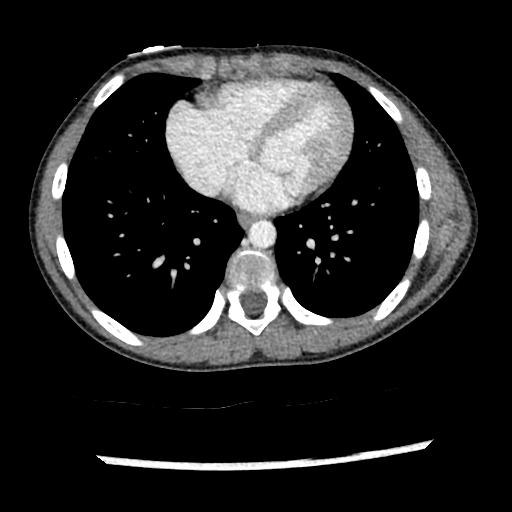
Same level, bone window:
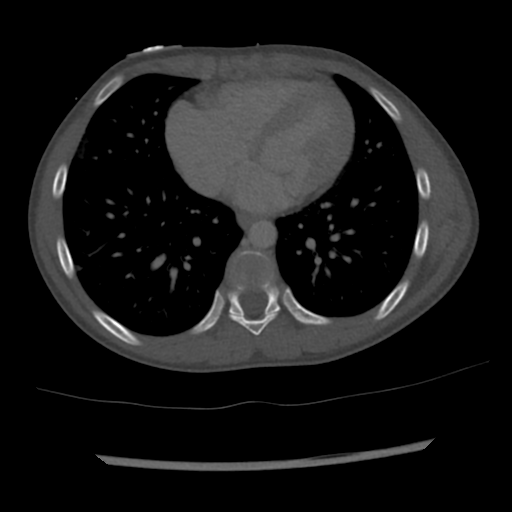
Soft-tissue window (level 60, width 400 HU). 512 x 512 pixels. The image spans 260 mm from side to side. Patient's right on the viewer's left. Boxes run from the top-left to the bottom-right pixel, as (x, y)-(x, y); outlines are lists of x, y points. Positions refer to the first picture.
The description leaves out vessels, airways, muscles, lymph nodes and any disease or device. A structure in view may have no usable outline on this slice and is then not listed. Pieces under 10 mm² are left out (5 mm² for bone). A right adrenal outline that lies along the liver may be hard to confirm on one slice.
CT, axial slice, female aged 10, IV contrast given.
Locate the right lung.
Outline (143, 74) (166, 74) (197, 81) (167, 110) (163, 129) (165, 147) (173, 168) (187, 186) (197, 194) (230, 208) (243, 232) (225, 262) (223, 277) (213, 292) (206, 313) (188, 329) (171, 335) (139, 333) (100, 308) (78, 278) (76, 273) (81, 268) (74, 263) (64, 235) (62, 198) (70, 164) (86, 127) (98, 108) (119, 88) with a hole (163, 253) (166, 260) (152, 270) (149, 265) (152, 261) (159, 261) with a hole (171, 267) (178, 269) (176, 283) (171, 291) (169, 289) (169, 269).
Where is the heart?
Outline (286, 71) (305, 71) (324, 77) (339, 89) (350, 108) (353, 122) (351, 148) (333, 181) (309, 202) (276, 216) (235, 209) (191, 187) (176, 168) (166, 140) (166, 123) (175, 103) (192, 89) (217, 78).
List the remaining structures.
Esophagus: (237, 211)-(259, 229)
Vertebral canal: (243, 294)-(263, 314)
Left lung: outline (334, 75) (344, 76) (362, 88) (392, 120) (411, 164) (417, 189) (417, 226) (403, 274) (378, 303) (362, 313) (342, 316) (321, 315) (306, 308) (283, 279) (276, 260) (276, 220) (300, 211) (329, 190) (354, 148) (356, 123) (352, 106) (334, 80) with a hole (308, 237) (316, 241) (315, 252) (305, 246) with a hole (316, 253) (321, 257) (322, 263) (316, 274) (316, 279) (312, 283) (311, 273) (315, 267) (313, 257)
Bone: (52, 164)-(66, 198); outline (58, 237) (62, 238) (65, 242) (71, 257) (73, 264) (73, 275) (70, 278) (64, 272) (59, 262) (56, 250) (56, 241); outline (93, 310) (99, 311) (116, 321) (134, 335) (141, 343) (139, 345) (133, 345) (117, 338) (98, 322) (92, 313); (94, 76)-(122, 106); outline (217, 291) (219, 291) (223, 297) (224, 303) (216, 322) (210, 328) (204, 331) (199, 333) (192, 333) (191, 331) (206, 316) (211, 309); outline (271, 274) (273, 275) (270, 282) (279, 291) (277, 303) (280, 309) (276, 316) (257, 335) (255, 335) (241, 324) (230, 318) (229, 309) (231, 304) (227, 294) (235, 290) (237, 284) (244, 286) (244, 288) (238, 295) (239, 303) (244, 312) (244, 317) (250, 320) (261, 319) (264, 316) (264, 310) (268, 302) (267, 294) (261, 287) (261, 284) (263, 283) (263, 279) (267, 278); (240, 249)-(267, 259); outline (286, 288) (289, 289) (293, 298) (303, 308) (318, 316) (328, 319) (330, 322) (326, 324) (317, 325) (306, 324) (296, 319) (282, 300) (282, 296); outline (371, 87) (375, 88) (382, 93) (398, 109) (401, 116) (401, 119) (399, 121) (394, 119) (380, 104) (371, 92); outline (405, 280) (408, 281) (408, 285) (402, 298) (387, 315) (378, 320) (375, 319) (374, 317) (384, 300) (399, 284); (414, 220)-(429, 257); (416, 168)-(431, 198)
Body surface (skin): outline (261, 45) (310, 46) (339, 52) (363, 64) (404, 94) (446, 141) (468, 180) (477, 211) (477, 234) (471, 254) (450, 288) (422, 314) (384, 339) (337, 359) (300, 365) (182, 371) (126, 357) (94, 339) (72, 320) (51, 292) (38, 267) (29, 233) (29, 203) (40, 161) (72, 109) (108, 70) (126, 57) (156, 46) (235, 48)